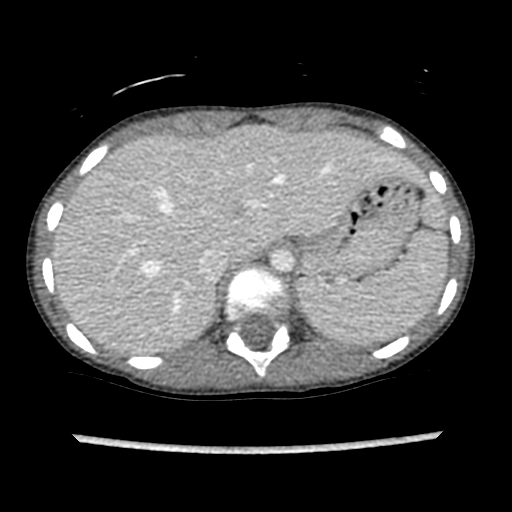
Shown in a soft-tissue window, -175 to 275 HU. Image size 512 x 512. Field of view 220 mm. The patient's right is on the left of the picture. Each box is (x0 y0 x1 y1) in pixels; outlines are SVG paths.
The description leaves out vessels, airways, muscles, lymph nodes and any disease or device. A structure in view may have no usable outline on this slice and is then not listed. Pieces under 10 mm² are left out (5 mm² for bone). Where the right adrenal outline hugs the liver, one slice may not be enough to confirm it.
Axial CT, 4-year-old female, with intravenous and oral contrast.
On this slice:
- Vertebral canal: outline M260 313L266 314L271 318L275 324L276 332L273 340L269 345L265 347H250L242 339L241 327L247 318L254 314Z
- Liver: outline M260 123L272 124L286 131L343 129L361 133L412 161L426 174L432 190L425 194L405 178L380 175L364 183L353 194L324 233L281 235L272 239L259 254L240 257L216 285V304L207 325L194 339L179 347L153 353H132L105 346L90 337L62 303L54 270L58 225L84 179L104 159L138 138L159 135L200 139L237 126Z
- Spleen: outline M428 196L440 200L447 220L448 269L434 304L410 327L381 343L347 344L324 335L300 307L296 291L298 279L310 275L355 281L392 265L415 232L420 204Z
- Stomach: outline M380 178L410 182L418 195L413 228L393 261L360 276L303 272L299 259L300 242L329 233L356 194Z
- Bone: (42 258 53 291); (47 202 63 230); (66 323 95 353); (80 146 107 174); (128 356 161 369); outline M253 268L267 272L272 276L281 286L282 293L272 295L269 299H266L264 303L267 305L264 307H254L246 310L245 304H242L241 306L235 304L232 307L236 310L234 312L236 317L230 319V314L227 311L229 305L227 297L229 293L228 288L236 275L241 271Z; outline M282 326L285 327L289 338L287 346L270 360L265 367L263 375H260L256 371L254 366L243 356L231 351L228 348L227 340L229 335L232 332H235L239 336L244 345L251 351L268 352L272 348V341L274 335Z; (373 336 408 358); (380 127 405 147); (429 171 446 193); (438 279 456 313); (449 216 460 243)
- Body surface (skin): outline M293 102L340 103L381 114L416 136L447 168L471 217L474 258L464 300L446 330L423 352L393 371L350 385L291 393L219 396L165 393L99 371L69 353L42 320L30 293L26 271L32 219L42 197L62 170L107 128L140 112L183 105L261 106Z